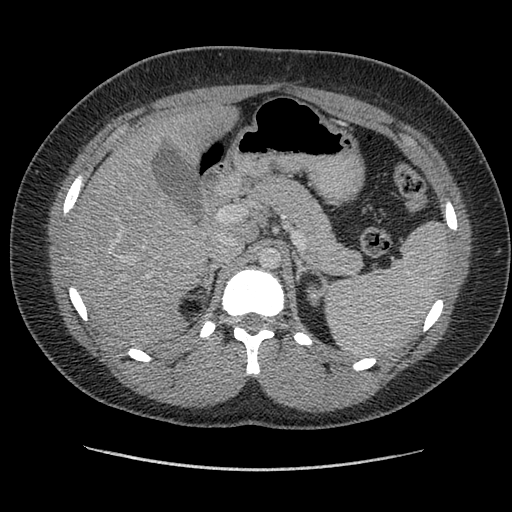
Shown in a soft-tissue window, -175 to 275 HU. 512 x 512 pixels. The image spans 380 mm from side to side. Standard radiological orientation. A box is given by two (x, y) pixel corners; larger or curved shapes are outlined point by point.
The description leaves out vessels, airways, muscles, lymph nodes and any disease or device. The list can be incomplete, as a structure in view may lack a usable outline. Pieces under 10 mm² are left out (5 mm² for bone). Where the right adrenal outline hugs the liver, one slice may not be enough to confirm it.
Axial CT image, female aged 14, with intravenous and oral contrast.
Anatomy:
| Label | Position |
|---|---|
| Liver | outline (222, 105) (234, 106) (237, 120) (209, 143) (197, 167) (184, 150) (170, 143) (162, 144) (150, 159) (153, 177) (167, 200) (176, 211) (200, 226) (208, 261) (202, 275) (178, 305) (186, 329) (166, 341) (129, 345) (95, 319) (78, 292) (72, 257) (73, 222) (78, 200) (97, 167) (136, 127) (168, 112) |
| Gallbladder | outline (164, 146) (170, 147) (181, 161) (196, 175) (199, 186) (199, 216) (196, 220) (193, 220) (171, 198) (152, 171) (152, 162) (155, 153) |
| Duodenum | outline (247, 126) (251, 126) (263, 144) (269, 161) (269, 170) (226, 204) (207, 209) (202, 202) (201, 178) (225, 157) (237, 136) |
| Large intestine | outline (216, 140) (222, 140) (225, 143) (227, 148) (226, 153) (219, 161) (211, 166) (204, 173) (202, 173) (202, 154) (205, 148); outline (371, 227) (378, 227) (385, 230) (392, 238) (392, 244) (389, 249) (379, 257) (367, 253) (360, 246) (360, 232) (363, 229); outline (399, 163) (403, 163) (416, 171) (422, 176) (424, 180) (426, 202) (420, 209) (414, 210) (409, 208) (402, 201) (398, 193) (394, 181) (394, 171) (395, 166) |
| Spinal canal | outline (247, 314) (256, 314) (262, 320) (262, 325) (260, 329) (255, 333) (247, 332) (242, 326) (242, 320) |
| Pancreas | outline (269, 175) (294, 180) (316, 200) (338, 243) (361, 253) (362, 264) (358, 271) (348, 276) (331, 276) (303, 260) (277, 216) (266, 205) (247, 198) (251, 185) |
| Stomach | outline (277, 96) (289, 96) (307, 103) (329, 122) (353, 136) (363, 158) (365, 180) (351, 201) (326, 200) (317, 191) (309, 174) (296, 174) (274, 167) (268, 145) (254, 125) (253, 118) (263, 102) |
| Left kidney | outline (310, 286) (314, 287) (317, 292) (317, 299) (313, 307) (307, 303) (307, 291) |
| Spleen | outline (433, 220) (443, 225) (448, 239) (448, 255) (435, 299) (419, 325) (395, 347) (376, 355) (355, 355) (342, 350) (328, 329) (324, 305) (327, 290) (340, 280) (366, 276) (391, 264) (399, 258) (406, 238) |
| Bones | outline (79, 176) (82, 184) (79, 187) (76, 200) (73, 205) (66, 212) (64, 212) (63, 207) (67, 193) (75, 179); outline (71, 288) (73, 288) (78, 293) (85, 306) (87, 315) (86, 319) (84, 319) (79, 314) (72, 303) (69, 291); outline (132, 348) (141, 350) (150, 359) (145, 362) (133, 358) (128, 353); (200, 321)-(214, 338); outline (246, 269) (261, 270) (271, 274) (278, 281) (284, 295) (283, 307) (276, 314) (268, 316) (250, 311) (234, 316) (223, 308) (222, 298) (227, 282) (238, 272); outline (236, 327) (243, 329) (252, 336) (263, 329) (269, 330) (273, 333) (273, 335) (270, 338) (263, 339) (259, 344) (259, 347) (257, 349) (257, 362) (259, 366) (259, 371) (256, 374) (247, 373) (246, 367) (248, 363) (246, 347) (241, 340) (237, 339) (234, 336) (234, 329); (294, 332)-(311, 344); outline (364, 358) (373, 358) (375, 362) (365, 369) (356, 370) (353, 365); outline (438, 300) (441, 300) (443, 304) (441, 313) (438, 316) (438, 318) (427, 329) (424, 330) (423, 327) (426, 316) (429, 313) (432, 306); outline (448, 202) (451, 204) (456, 217) (457, 226) (455, 229) (451, 228) (446, 221) (446, 204) |
| Skin surface | outline (198, 46) (325, 50) (372, 58) (400, 68) (430, 86) (473, 135) (493, 174) (510, 223) (510, 282) (499, 315) (481, 346) (457, 370) (424, 395) (378, 419) (336, 429) (292, 431) (261, 425) (185, 427) (123, 411) (87, 395) (51, 363) (34, 340) (18, 308) (10, 274) (12, 213) (28, 165) (58, 122) (101, 83) (150, 56) |